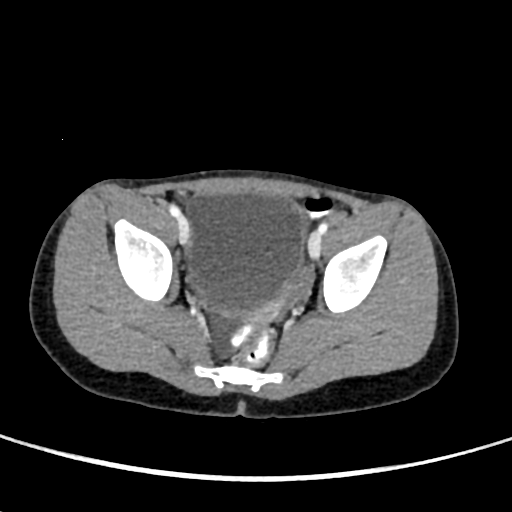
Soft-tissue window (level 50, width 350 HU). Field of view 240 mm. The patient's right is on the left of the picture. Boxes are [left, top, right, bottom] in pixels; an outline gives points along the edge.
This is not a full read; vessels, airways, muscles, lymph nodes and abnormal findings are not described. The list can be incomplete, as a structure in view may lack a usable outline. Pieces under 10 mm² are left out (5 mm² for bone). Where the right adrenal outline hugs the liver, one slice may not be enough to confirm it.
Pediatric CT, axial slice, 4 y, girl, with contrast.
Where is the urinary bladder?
Outline 252,190 285,194 301,210 305,222 301,266 287,290 270,303 244,311 222,309 202,297 190,276 188,204 202,192.
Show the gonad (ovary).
At [290, 274, 311, 301].
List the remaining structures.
- Rectum: [231, 324, 272, 366]
- Uterus and cervix: outline 283,298 284,301 279,311 268,322 252,322 240,317 246,313 266,308
- Large intestine: [303, 194, 335, 219]
- Skeleton: outline 121,219 156,237 169,251 172,261 170,282 165,293 158,300 148,300 141,297 127,284 122,275 115,247 114,227; outline 197,366 202,368 221,368 225,366 235,366 238,368 246,368 260,374 279,373 282,377 279,382 269,381 262,384 256,391 251,388 252,386 250,384 238,384 229,381 223,381 223,385 221,387 218,387 211,377 198,375 195,371 195,368; outline 378,235 386,241 386,248 373,285 357,305 342,312 333,312 328,307 323,293 325,270 330,260 340,252
- Outer skin contour: outline 231,168 285,172 386,194 405,201 421,214 438,237 449,260 458,307 456,352 448,370 436,384 401,405 380,411 308,421 256,422 181,414 108,399 82,388 56,365 32,328 29,294 40,247 60,213 87,188 104,180 155,178